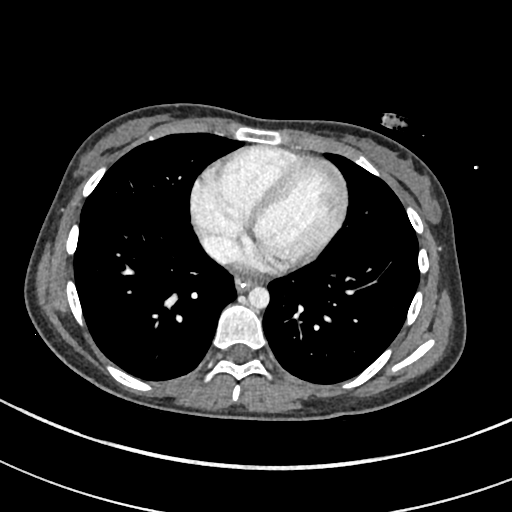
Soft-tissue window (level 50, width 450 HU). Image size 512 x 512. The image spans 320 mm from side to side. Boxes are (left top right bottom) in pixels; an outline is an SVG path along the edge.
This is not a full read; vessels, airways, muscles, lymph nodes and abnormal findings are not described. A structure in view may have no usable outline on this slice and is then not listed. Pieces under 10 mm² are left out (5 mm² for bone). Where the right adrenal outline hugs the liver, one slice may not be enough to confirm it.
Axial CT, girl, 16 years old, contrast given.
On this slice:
Right lung at outline M171 134H213L240 143L207 164L193 180L189 192L191 229L201 249L232 277L235 297L220 311L211 342L190 371L169 379H144L115 363L94 340L76 288L74 255L84 204L108 170L136 147Z with a hole M125 263L136 272L133 276H123L118 272Z with a hole M174 291L179 299L168 310L162 304Z with a hole M153 313H157L160 320L155 329Z with a hole M176 313L184 318L180 324L175 320Z. Right breast at outline M168 113L175 114L177 117L154 125L125 144L106 153L78 175L74 174L77 160L85 148L116 124L136 116Z. Heart: outline M258 144L328 160L341 174L347 196L343 221L317 256L273 277L247 275L218 263L202 245L190 213L192 189L202 171L230 152Z. Spinal canal: outline M239 343L246 345L250 350V358L245 363L233 362L227 357L229 347Z. Esophagus at outline M238 276L250 278L255 282V285L250 291L246 293H239L235 286V279Z. Left lung: outline M331 154L342 156L376 176L397 197L417 239L419 280L398 332L364 369L334 383H315L294 375L280 364L264 332L263 320L270 303L268 285L314 262L344 225L350 203L348 184L342 172L328 158Z with a hole M376 278L375 284L357 290L351 296L343 292Z with a hole M299 303L304 307L300 315L301 340L297 323L291 318Z. Left breast at outline M328 128L352 130L381 138L399 147L417 160L427 171L435 186L443 212L442 221L438 225L433 224L411 191L398 178L352 146L325 135L324 131Z. The bones are at (66 225 78 253); outline M68 282H71L75 287V291L81 308V323H79L74 316L67 299L66 288Z; outline M101 168H104L103 174L93 189L85 196L83 194V188L85 184Z; outline M108 367L115 368L147 384L150 388L148 390H139L127 386L119 382L110 373Z; outline M256 359L263 366L269 376L263 373L253 372L238 379L230 373L225 371H219L213 374L208 380H204L205 377L222 360L240 366Z; outline M232 306H243L251 310L259 320L261 334L264 340V343L260 347L254 349L245 343L237 342L222 348L218 347L214 343L220 318L223 312Z; (232 385 239 400); outline M240 128H250L253 130L276 132L279 135L280 141L278 143L271 144L251 141L247 139H239L236 137V132Z; outline M387 350L390 351L389 357L386 362L372 376L359 385L348 388L343 386L353 381Z; (356 156 378 175); outline M431 339L434 342L432 346L416 360L395 371L392 370L393 366L407 358L423 343Z; (407 208 423 232); outline M418 292L422 296V303L415 319L409 324L407 322L408 310L415 295Z; (418 249 428 272). Skin surface at outline M176 102L217 106L278 121L332 120L355 124L387 133L414 154L443 189L453 221L465 306V342L455 364L432 385L398 403L369 413L320 421H245L239 418L214 421L163 413L113 397L73 371L40 336L26 307L24 282L38 234L70 161L91 134L127 112Z.